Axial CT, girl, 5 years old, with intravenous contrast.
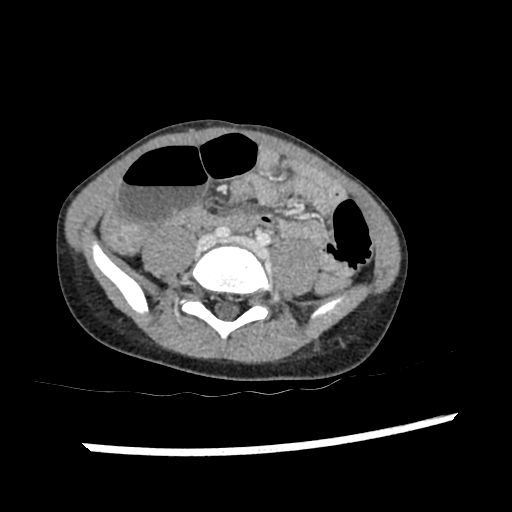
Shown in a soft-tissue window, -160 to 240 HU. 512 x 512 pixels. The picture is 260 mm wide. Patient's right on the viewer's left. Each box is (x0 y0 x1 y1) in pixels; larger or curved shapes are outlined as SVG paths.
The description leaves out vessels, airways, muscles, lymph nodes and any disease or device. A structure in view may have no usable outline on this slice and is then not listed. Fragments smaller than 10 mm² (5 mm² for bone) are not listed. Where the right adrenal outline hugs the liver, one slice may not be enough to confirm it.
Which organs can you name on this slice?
Large intestine and small intestine.
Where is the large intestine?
Outline M110 201H113L117 211L126 220L143 227L147 231L140 248L133 255L125 256L116 253L109 248L102 239L100 231L101 221Z; outline M260 213H270L275 216L277 220L272 229H269L264 225L258 224L245 232H238L240 226L247 219Z; outline M349 197L356 200L367 219L373 239L374 253L371 259L351 277L350 285L331 294L318 295L314 292V287L320 272L322 270L331 272L335 268L325 249L330 240L332 210L338 203Z.
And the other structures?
Small intestine: outline M228 131L245 133L276 152L324 170L347 189V195L331 208L326 217L307 203L290 199L271 211L251 214L237 228L219 225L199 234L178 224L148 226L136 223L118 210L114 199L116 185L125 168L140 154L160 145L198 144Z; outline M280 218L297 221L303 219H313L318 222L324 230L327 238L324 246V253L333 264V269L325 270L319 266L318 250L312 241L299 237H276L274 235V231Z
Bones: outline M95 245L100 248L111 262L139 286L147 305L146 311L140 312L135 310L128 303L120 289L98 267L93 256V247Z; outline M184 298L190 301L199 302L216 318L222 321L233 322L254 306H260L265 308L267 310V315L262 319L249 321L232 330L225 337H222L218 331L205 320L183 310L180 301Z; outline M225 246L251 252L263 269L269 286L266 289L262 287L248 293L218 291L203 286L193 274L197 263L208 252Z; (314 299 339 315)
Skin surface: outline M197 120L217 121L236 127L263 126L294 136L361 181L395 218L406 246L405 281L383 337L373 352L355 368L313 381H232L206 377L108 347L91 336L73 316L60 285L56 256L58 218L67 197L92 173L151 134L175 124Z